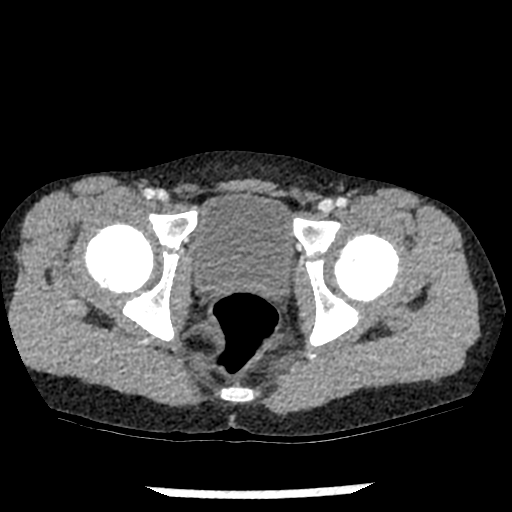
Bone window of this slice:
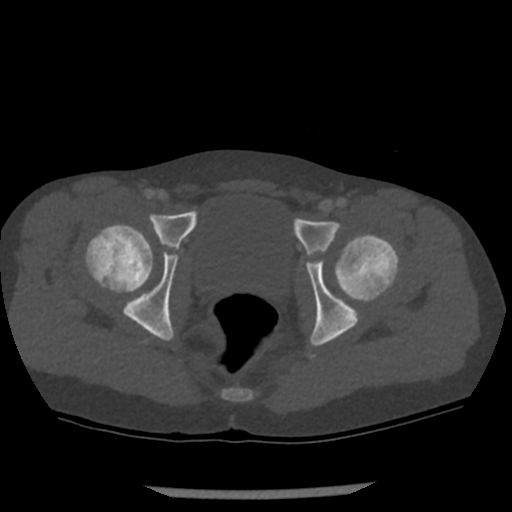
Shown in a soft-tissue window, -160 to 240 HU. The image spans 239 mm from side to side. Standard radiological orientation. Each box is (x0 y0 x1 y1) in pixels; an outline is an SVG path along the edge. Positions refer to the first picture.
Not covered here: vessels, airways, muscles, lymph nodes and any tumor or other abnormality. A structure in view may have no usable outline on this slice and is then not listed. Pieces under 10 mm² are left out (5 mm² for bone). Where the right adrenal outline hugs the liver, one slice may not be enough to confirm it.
Pediatric CT, axial slice, 7 y, boy, contrast-enhanced.
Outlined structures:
| Structure | Location |
|---|---|
| Right femoral head | outline M113 224H124L139 232L147 241L152 254V268L147 278L136 289L127 293H114L100 287L88 273L84 262L85 249L90 239L102 228Z |
| Urinary bladder | outline M230 193L276 201L289 215L292 255L285 297L273 296L250 286L206 294L196 290V239L202 210L212 198Z |
| Rectum | outline M235 290H251L271 300L281 313V325L264 355L242 375L230 380L213 367L221 339L207 316V310L213 299Z |
| Left femoral head | outline M361 235H372L384 240L392 246L398 257L393 282L381 295L369 301L348 296L341 288L334 272V264L344 245L352 238Z |
| Other bones | outline M166 253H174L178 258L169 294V315L173 335L168 340L155 336L128 317L123 311L128 301L151 290L158 284L162 277L164 254Z; (150 210 197 248); (222 388 251 400); (294 218 338 255); outline M317 260L323 264L322 274L326 287L332 294L343 300L357 313V322L351 328L334 339L320 345H314L310 341L316 316V304L306 268L308 262Z |
| Skin surface | outline M221 150L266 152L299 158L345 174L406 188L455 211L480 243L503 300V316L495 343L473 387L455 401L412 415L366 427L303 437H274L236 431L203 434L139 431L77 417L50 404L26 367L1 302V224L28 196L56 180L94 172L133 170Z |